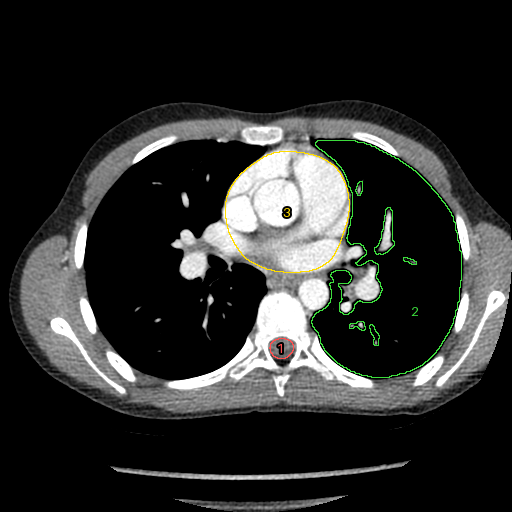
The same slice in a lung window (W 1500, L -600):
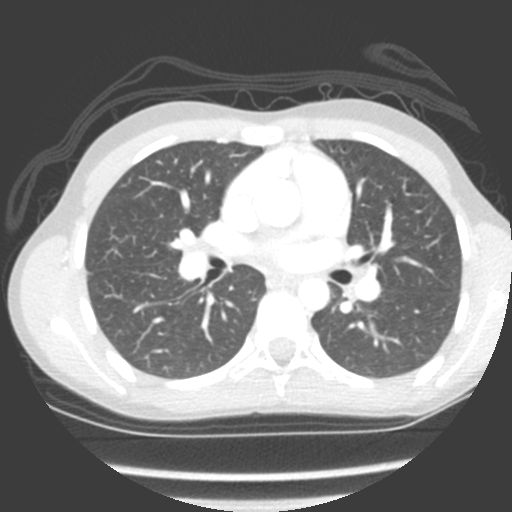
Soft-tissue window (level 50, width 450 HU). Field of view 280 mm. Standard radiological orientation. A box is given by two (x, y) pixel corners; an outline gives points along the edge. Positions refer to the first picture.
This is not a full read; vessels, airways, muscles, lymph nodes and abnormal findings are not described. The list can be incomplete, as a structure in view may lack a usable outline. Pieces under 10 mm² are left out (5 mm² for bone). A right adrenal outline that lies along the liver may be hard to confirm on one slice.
Pediatric CT, axial slice, male aged 12, IV and oral contrast given.
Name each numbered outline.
1: vertebral canal
2: left lung
3: heart
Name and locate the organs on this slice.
Vertebral canal: outline (278, 338) (288, 339) (293, 344) (292, 352) (285, 358) (277, 358) (273, 356) (270, 352) (270, 343)
Right lung: outline (193, 140) (213, 140) (223, 144) (240, 142) (258, 146) (262, 153) (229, 183) (216, 220) (208, 223) (199, 234) (184, 227) (170, 242) (172, 248) (181, 251) (177, 271) (185, 280) (199, 279) (202, 282) (211, 267) (211, 257) (222, 260) (229, 272) (234, 265) (245, 264) (263, 275) (265, 292) (257, 304) (255, 318) (243, 344) (228, 361) (199, 375) (167, 378) (134, 367) (100, 328) (88, 294) (84, 264) (86, 242) (98, 207) (125, 172) (162, 148) with a hole (183, 190) (190, 201) (187, 208) (181, 203) (180, 193) with a hole (209, 292) (214, 302) (207, 311) (205, 298)
Left lung: outline (317, 140) (355, 140) (398, 158) (431, 186) (453, 216) (461, 251) (459, 301) (453, 323) (436, 352) (422, 365) (405, 373) (371, 377) (350, 371) (324, 350) (312, 326) (314, 314) (330, 301) (331, 272) (346, 270) (351, 275) (348, 283) (338, 284) (342, 298) (339, 310) (344, 314) (350, 312) (359, 300) (375, 300) (382, 289) (376, 278) (376, 263) (371, 260) (361, 265) (355, 263) (366, 251) (359, 243) (350, 244) (346, 238) (352, 215) (352, 193) (343, 171) (315, 145) with a hole (388, 207) (392, 211) (394, 244) (386, 252) (377, 254) (374, 248) (381, 238) with a hole (371, 324) (379, 336) (377, 345) (373, 343)
Heart: outline (279, 151) (304, 152) (327, 160) (340, 172) (347, 188) (349, 211) (340, 243) (328, 262) (309, 271) (283, 272) (261, 267) (241, 254) (228, 232) (225, 201) (231, 185) (251, 164)
Thymus: (281, 143)-(316, 151)
Esophagus: (277, 273)-(300, 286)
Bone: outline (55, 317) (61, 317) (68, 323) (91, 361) (106, 377) (121, 386) (125, 391) (123, 393) (119, 392) (108, 383) (88, 363) (79, 348) (68, 337) (56, 333) (51, 328) (50, 322); outline (83, 225) (85, 225) (86, 227) (85, 246) (82, 263) (79, 267) (77, 267) (74, 260) (74, 248) (78, 232); outline (82, 298) (84, 298) (87, 301) (93, 314) (95, 321) (94, 333) (92, 333) (87, 328) (84, 322) (80, 309) (80, 300); outline (109, 351) (119, 356) (129, 366) (135, 378) (133, 381) (130, 381) (122, 376) (109, 362) (107, 358) (107, 352); outline (170, 136) (175, 137) (170, 143) (155, 149) (135, 162) (133, 161) (135, 156) (146, 146); outline (280, 292) (295, 298) (305, 312) (304, 330) (310, 339) (307, 350) (315, 360) (321, 363) (311, 349) (316, 337) (323, 352) (334, 363) (369, 380) (371, 387) (353, 387) (335, 375) (327, 379) (320, 371) (307, 365) (291, 368) (289, 364) (295, 355) (296, 343) (284, 335) (274, 337) (268, 342) (267, 349) (276, 368) (258, 366) (238, 379) (232, 377) (230, 372) (247, 359) (246, 356) (231, 366) (220, 380) (209, 385) (191, 389) (168, 385) (173, 381) (213, 372) (234, 358) (248, 338) (253, 344) (259, 331) (257, 320) (262, 301) (268, 295); outline (252, 127) (279, 128) (281, 129) (281, 138) (275, 142) (264, 144) (248, 142) (243, 135) (243, 130); (274, 375)-(288, 395); outline (356, 132) (370, 134) (382, 139) (388, 143) (396, 151) (397, 154) (393, 154) (369, 141) (355, 137) (354, 134); outline (440, 356) (443, 360) (436, 372) (424, 383) (415, 385) (414, 383) (420, 370) (431, 361); outline (493, 290) (500, 291) (504, 295) (505, 299) (503, 303) (486, 318) (475, 343) (460, 364) (441, 385) (437, 385) (436, 384) (438, 379) (456, 364) (468, 348) (484, 314) (487, 304) (487, 298); (455, 293)-(468, 331); outline (458, 216) (462, 219) (468, 235) (470, 251) (466, 259) (462, 251) (460, 237) (458, 233)
Body surface (skin): outline (334, 100) (379, 104) (424, 125) (443, 142) (474, 187) (510, 224) (510, 301) (487, 364) (468, 390) (444, 407) (420, 415) (270, 411) (192, 419) (146, 419) (114, 411) (85, 397) (52, 377) (33, 359) (16, 331) (10, 312) (12, 273) (22, 250) (60, 200) (81, 160) (104, 133) (138, 112) (169, 103) (193, 102) (252, 112) (274, 112)